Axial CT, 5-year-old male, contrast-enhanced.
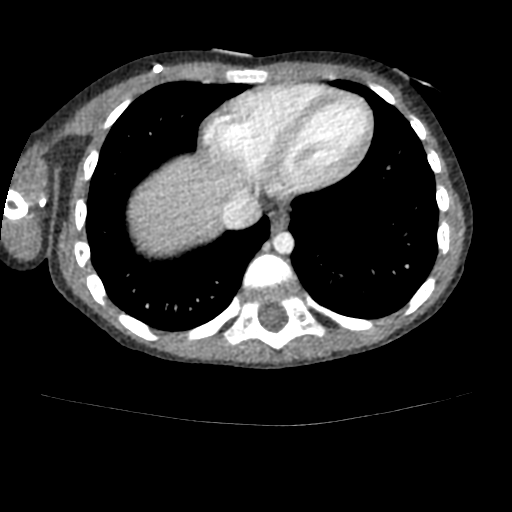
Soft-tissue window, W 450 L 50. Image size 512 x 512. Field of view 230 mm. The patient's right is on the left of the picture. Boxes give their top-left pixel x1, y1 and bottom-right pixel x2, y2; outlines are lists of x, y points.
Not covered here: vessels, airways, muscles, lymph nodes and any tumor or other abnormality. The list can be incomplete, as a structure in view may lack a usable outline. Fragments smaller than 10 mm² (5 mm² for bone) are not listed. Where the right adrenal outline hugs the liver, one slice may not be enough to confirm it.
On this slice:
The spinal canal is at outline [268, 304, 277, 304, 284, 309, 286, 313, 286, 320, 282, 327, 278, 329, 268, 329, 261, 324, 259, 319, 259, 312, 264, 306]. Right lung at outline [169, 82, 240, 84, 244, 89, 225, 99, 201, 120, 192, 149, 170, 155, 129, 190, 123, 209, 123, 224, 132, 252, 151, 265, 170, 262, 213, 243, 227, 231, 245, 230, 263, 217, 269, 221, 269, 234, 247, 263, 239, 287, 227, 306, 211, 319, 179, 330, 154, 327, 126, 312, 110, 298, 92, 263, 86, 231, 90, 182, 106, 137, 137, 98]. Left lung: outline [341, 81, 364, 86, 409, 123, 433, 174, 437, 207, 437, 252, 433, 264, 400, 307, 379, 317, 345, 315, 319, 303, 303, 285, 292, 264, 292, 253, 296, 247, 290, 230, 294, 201, 325, 190, 350, 175, 366, 157, 374, 137, 372, 106, 363, 95, 340, 86, 338, 83]. Heart: outline [288, 81, 320, 84, 360, 97, 371, 112, 371, 138, 356, 165, 333, 183, 294, 195, 262, 195, 238, 183, 212, 163, 200, 146, 198, 133, 205, 119, 232, 98, 258, 86]. Esophagus at x1=271 y1=210 x2=289 y2=233. Liver: outline [195, 154, 201, 154, 241, 187, 223, 207, 222, 231, 203, 243, 171, 255, 145, 255, 136, 247, 130, 233, 127, 217, 130, 198, 140, 184, 161, 166]. Bones at outline [11, 190, 16, 191, 28, 204, 26, 214, 15, 220, 8, 218, 4, 214, 4, 208, 7, 202, 9, 192]; x1=74 y1=242 x2=89 y2=266; x1=75 y1=200 x2=86 y2=229; x1=83 y1=150 x2=97 y2=179; x1=86 y1=274 x2=104 y2=304; outline [127, 99, 129, 100, 129, 102, 126, 107, 109, 126, 104, 127, 104, 124, 111, 112]; x1=119 y1=314 x2=156 y2=340; outline [291, 297, 296, 297, 302, 301, 314, 322, 323, 329, 322, 335, 303, 334, 296, 336, 279, 348, 275, 348, 258, 338, 248, 338, 232, 344, 226, 338, 225, 333, 240, 316, 242, 310, 240, 309, 213, 334, 198, 339, 189, 338, 189, 333, 192, 330, 214, 319, 235, 298, 237, 298, 241, 308, 247, 303, 256, 302, 258, 304, 257, 318, 260, 325, 270, 332, 277, 333, 289, 319, 282, 301]; x1=227 y1=70 x2=267 y2=82; outline [265, 254, 269, 254, 276, 258, 280, 258, 285, 262, 289, 267, 291, 276, 286, 280, 282, 280, 281, 282, 271, 286, 246, 286, 244, 284, 244, 280, 248, 268, 255, 259]; outline [307, 297, 309, 297, 317, 305, 336, 314, 349, 318, 356, 318, 368, 321, 371, 323, 371, 327, 364, 330, 351, 330, 349, 328, 344, 327, 330, 316, 308, 305, 306, 299]; x1=370 y1=85 x2=394 y2=103; x1=406 y1=278 x2=434 y2=314; x1=410 y1=116 x2=426 y2=139; x1=428 y1=150 x2=441 y2=172; x1=436 y1=186 x2=449 y2=211; x1=437 y1=222 x2=449 y2=253. Skin surface at outline [212, 49, 255, 55, 297, 51, 344, 52, 391, 66, 413, 83, 451, 147, 471, 205, 471, 238, 463, 269, 448, 297, 427, 319, 383, 345, 318, 363, 263, 369, 182, 362, 150, 355, 119, 342, 71, 304, 45, 272, 1, 264, 1, 204, 35, 131, 83, 89, 129, 62, 165, 52].